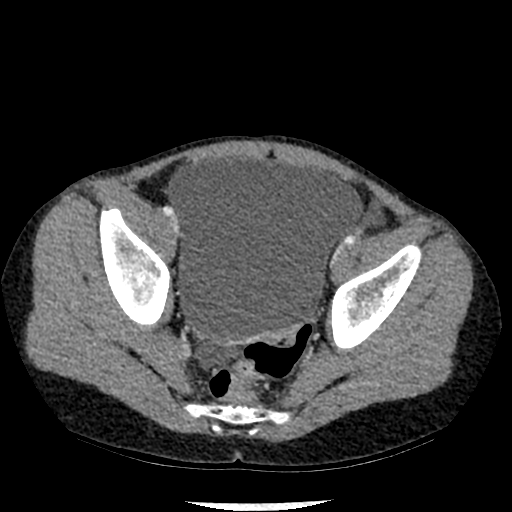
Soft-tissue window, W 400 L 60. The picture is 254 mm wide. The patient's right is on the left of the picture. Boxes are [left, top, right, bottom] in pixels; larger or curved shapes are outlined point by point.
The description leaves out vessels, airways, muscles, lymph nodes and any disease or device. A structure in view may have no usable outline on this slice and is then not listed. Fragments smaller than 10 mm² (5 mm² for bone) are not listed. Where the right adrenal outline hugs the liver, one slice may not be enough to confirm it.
Transverse CT slice, 8 y, girl, contrast-enhanced.
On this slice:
Large bowel: outline 307,321 312,321 315,324 313,335 297,367 287,379 282,381 246,380 236,372 233,364 240,356 247,340 276,334; outline 372,198 375,198 379,201 386,217 385,222 381,226 376,228 366,227 362,223 364,214
Bladder: outline 232,156 284,160 323,170 351,185 363,205 358,222 329,252 323,289 313,313 285,329 243,339 202,333 192,329 185,320 179,289 180,223 167,189 171,175 185,164
Rectum: outline 220,366 226,366 230,368 242,380 253,384 258,393 258,403 255,405 241,405 213,399 208,391 207,380 211,373
Bone: outline 113,208 119,210 125,224 159,256 169,272 163,311 152,324 140,324 130,318 120,306 108,282 100,240 100,220 103,211; outline 188,405 199,405 206,407 214,406 209,410 209,412 218,415 222,412 219,406 231,406 233,408 240,406 243,408 246,407 248,409 253,408 256,410 253,412 253,414 257,418 265,419 259,421 235,423 203,413 198,416 194,416 186,409; [269, 412, 288, 423]; outline 407,245 415,246 420,252 420,258 403,295 385,319 364,340 350,348 339,347 334,341 331,325 332,302 338,288 379,266
Body surface (skin): outline 257,135 300,138 338,152 444,217 471,245 495,288 500,321 489,358 469,395 444,426 426,437 377,455 316,466 173,461 111,447 77,434 59,418 32,378 1,300 1,267 21,231 46,202 92,173 196,140